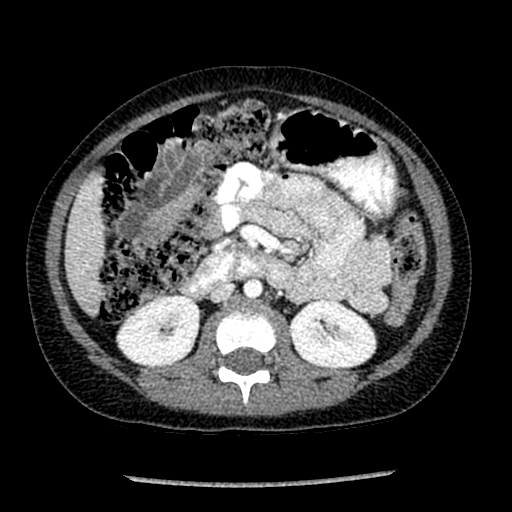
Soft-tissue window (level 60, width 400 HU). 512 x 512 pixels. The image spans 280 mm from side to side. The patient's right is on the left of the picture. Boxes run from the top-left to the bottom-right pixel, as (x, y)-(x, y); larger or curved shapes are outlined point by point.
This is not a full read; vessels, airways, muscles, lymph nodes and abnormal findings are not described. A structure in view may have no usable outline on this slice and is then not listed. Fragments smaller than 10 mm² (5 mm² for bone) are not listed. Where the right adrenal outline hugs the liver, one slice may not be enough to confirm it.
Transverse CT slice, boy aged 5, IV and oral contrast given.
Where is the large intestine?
Outline (112, 150) (120, 152) (128, 161) (142, 192) (141, 199) (119, 216) (115, 228) (119, 237) (136, 242) (163, 238) (183, 220) (197, 198) (210, 191) (212, 199) (205, 215) (205, 228) (213, 246) (176, 289) (144, 301) (119, 322) (107, 324) (100, 319) (103, 305) (100, 271) (107, 239) (102, 211) (104, 160); outline (244, 98) (256, 98) (269, 109) (268, 135) (274, 166) (271, 169) (261, 169) (249, 161) (242, 160) (230, 164) (218, 175) (212, 171) (210, 165) (196, 160) (191, 155) (188, 143) (202, 111); outline (406, 210) (413, 210) (419, 218) (424, 237) (425, 259) (423, 272) (417, 282) (409, 310) (401, 324) (395, 327) (388, 325) (384, 320) (392, 293) (394, 263) (392, 233) (398, 217).
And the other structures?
Spinal canal: outline (241, 348) (252, 349) (259, 353) (261, 356) (261, 366) (254, 371) (245, 373) (237, 372) (230, 368) (227, 364) (228, 356) (232, 352)
Liver: outline (96, 168) (99, 168) (102, 174) (100, 219) (103, 256) (98, 273) (101, 302) (98, 312) (90, 316) (78, 303) (70, 288) (65, 263) (65, 239) (78, 192) (86, 177)
Stomach: outline (302, 108) (321, 110) (349, 122) (372, 135) (389, 151) (399, 182) (397, 203) (391, 215) (382, 221) (372, 217) (330, 181) (287, 168) (278, 162) (272, 149) (274, 127) (283, 117)
Duodenum: outline (252, 254) (266, 256) (292, 266) (294, 272) (287, 286) (277, 288) (263, 277) (248, 273) (235, 275) (222, 281) (201, 297) (193, 297) (186, 292) (185, 283) (187, 279) (197, 267) (209, 259) (219, 255)
Small intestine: outline (190, 104) (199, 105) (200, 110) (185, 149) (197, 164) (222, 178) (231, 167) (240, 163) (261, 171) (298, 172) (313, 176) (336, 190) (361, 214) (368, 237) (380, 235) (387, 240) (390, 282) (381, 290) (389, 298) (382, 312) (364, 314) (354, 309) (346, 298) (314, 298) (301, 304) (290, 301) (285, 296) (286, 290) (311, 248) (297, 239) (270, 233) (250, 221) (212, 238) (207, 216) (215, 194) (209, 188) (193, 199) (181, 219) (166, 233) (148, 239) (131, 239) (119, 233) (122, 216) (140, 203) (145, 194) (136, 169) (120, 146) (121, 141) (134, 128)
Right kidney: outline (168, 295) (185, 296) (198, 308) (199, 323) (192, 348) (182, 359) (173, 363) (143, 365) (132, 361) (118, 346) (119, 328) (139, 308)
Left kidney: outline (315, 300) (337, 302) (369, 325) (376, 341) (375, 350) (370, 357) (354, 367) (332, 368) (314, 365) (299, 355) (292, 342) (290, 325) (296, 314)
Skeleton: outline (235, 312) (242, 316) (242, 320) (248, 320) (252, 316) (257, 318) (259, 315) (262, 317) (273, 330) (275, 340) (274, 344) (267, 351) (260, 351) (250, 346) (240, 346) (223, 353) (218, 347) (216, 340) (218, 326) (224, 318) (228, 318) (231, 315) (235, 316) (237, 314) (234, 313); outline (222, 367) (229, 369) (239, 375) (249, 375) (255, 373) (258, 370) (267, 371) (269, 374) (269, 380) (265, 383) (253, 383) (249, 388) (247, 401) (245, 403) (242, 397) (241, 388) (238, 384) (233, 381) (224, 382) (220, 379) (218, 372)
Outer skin contour: outline (226, 65) (306, 68) (357, 87) (409, 126) (429, 150) (455, 194) (465, 220) (471, 255) (471, 288) (463, 334) (453, 360) (436, 386) (418, 404) (392, 419) (359, 427) (282, 434) (178, 432) (121, 422) (98, 415) (76, 400) (56, 378) (42, 354) (28, 300) (26, 246) (32, 216) (48, 182) (82, 139) (130, 98) (174, 76)